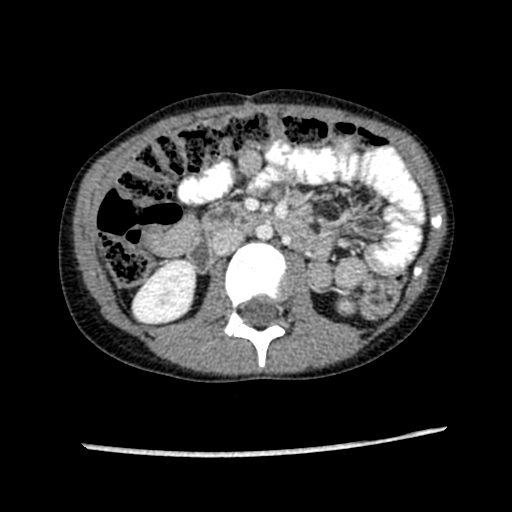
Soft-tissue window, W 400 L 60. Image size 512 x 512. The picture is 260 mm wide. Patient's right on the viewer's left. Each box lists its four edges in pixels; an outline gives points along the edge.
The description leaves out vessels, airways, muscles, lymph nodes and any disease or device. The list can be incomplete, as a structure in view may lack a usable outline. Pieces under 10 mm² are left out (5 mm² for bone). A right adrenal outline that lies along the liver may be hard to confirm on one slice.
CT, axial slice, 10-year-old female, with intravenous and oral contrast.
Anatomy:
Large intestine at outline (241, 110) (350, 121) (390, 141) (378, 147) (340, 139) (318, 146) (299, 146) (274, 139) (263, 150) (247, 147) (234, 157) (224, 155) (204, 169) (180, 178) (174, 193) (183, 207) (183, 217) (170, 225) (146, 225) (142, 228) (141, 241) (154, 260) (153, 268) (137, 285) (120, 287) (104, 263) (95, 233) (96, 212) (109, 187) (134, 153) (155, 136); left=359, top=271, right=407, bottom=320. The right kidney is at outline (174, 260) (186, 260) (194, 268) (195, 290) (191, 306) (181, 316) (165, 323) (149, 324) (136, 320) (131, 311) (133, 297) (158, 268). The small intestine is at left=143, top=212, right=198, bottom=256; left=176, top=158, right=235, bottom=205; outline (276, 140) (301, 148) (348, 143) (358, 153) (394, 146) (417, 182) (424, 201) (425, 219) (420, 224) (422, 239) (415, 257) (392, 274) (370, 271) (352, 290) (342, 289) (334, 282) (322, 289) (313, 286) (306, 277) (308, 264) (332, 263) (350, 256) (362, 259) (365, 247) (382, 237) (385, 229) (383, 212) (391, 203) (358, 181) (352, 185) (342, 181) (322, 185) (278, 182) (261, 196) (245, 193) (246, 180) (238, 165) (239, 156) (248, 148) (262, 152). The duodenum is at outline (228, 201) (238, 202) (246, 212) (250, 213) (266, 214) (276, 219) (285, 219) (289, 216) (299, 218) (324, 240) (322, 253) (312, 256) (291, 248) (289, 245) (292, 237) (289, 234) (281, 235) (266, 221) (258, 223) (251, 233) (240, 228) (227, 227) (212, 236) (213, 263) (206, 273) (200, 273) (186, 254) (198, 232) (203, 215). The left kidney is at left=335, top=297, right=356, bottom=315. The skeleton is at outline (251, 243) (267, 244) (271, 249) (277, 251) (283, 257) (283, 272) (279, 278) (274, 296) (260, 293) (234, 304) (226, 291) (226, 272) (236, 252); outline (233, 314) (236, 314) (244, 324) (257, 332) (262, 332) (274, 325) (282, 328) (283, 333) (273, 338) (269, 342) (265, 351) (265, 362) (262, 366) (259, 364) (258, 361) (258, 351) (249, 339) (238, 337) (233, 334) (229, 335) (226, 333) (225, 329); left=432, top=216, right=441, bottom=227. Outer skin contour: outline (271, 89) (319, 92) (375, 110) (410, 129) (434, 155) (451, 196) (454, 236) (443, 281) (428, 312) (403, 341) (383, 355) (355, 369) (316, 379) (195, 382) (145, 371) (108, 355) (88, 340) (74, 322) (60, 282) (60, 220) (76, 174) (104, 144) (168, 104) (206, 93) (252, 93).